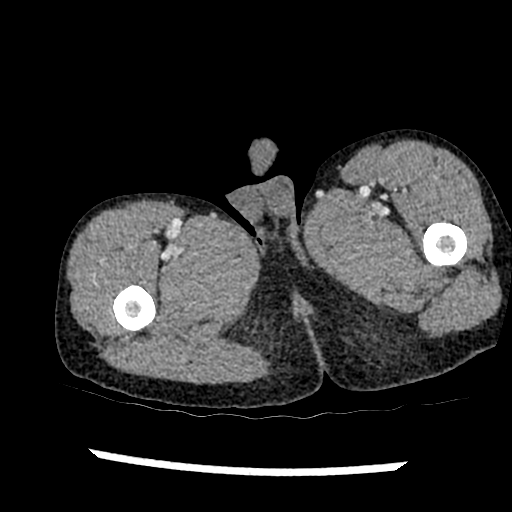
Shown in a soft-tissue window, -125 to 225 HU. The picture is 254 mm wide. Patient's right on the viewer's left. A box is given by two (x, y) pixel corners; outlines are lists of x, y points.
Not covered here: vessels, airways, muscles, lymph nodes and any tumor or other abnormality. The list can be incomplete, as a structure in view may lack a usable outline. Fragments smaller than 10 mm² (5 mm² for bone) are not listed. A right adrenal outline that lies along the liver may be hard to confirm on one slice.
CT, axial slice, 9 y, male, IV contrast given.
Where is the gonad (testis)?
At (228, 175)-(294, 222); 5.4 cm².
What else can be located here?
- Bones: (113, 285)-(155, 330); (423, 223)-(467, 265)
- Skin surface: outline (391, 130) (428, 132) (460, 149) (481, 171) (510, 221) (510, 301) (497, 336) (483, 352) (445, 373) (414, 383) (374, 391) (356, 391) (329, 384) (295, 402) (259, 409) (184, 407) (137, 399) (94, 385) (76, 376) (64, 364) (55, 336) (60, 262) (70, 233) (91, 208) (110, 198) (139, 193) (181, 194) (215, 203) (224, 202) (227, 200) (225, 193) (234, 188) (237, 190) (253, 176) (251, 152) (259, 143) (271, 149) (275, 171) (288, 175) (296, 187) (303, 189) (334, 153) (358, 140)